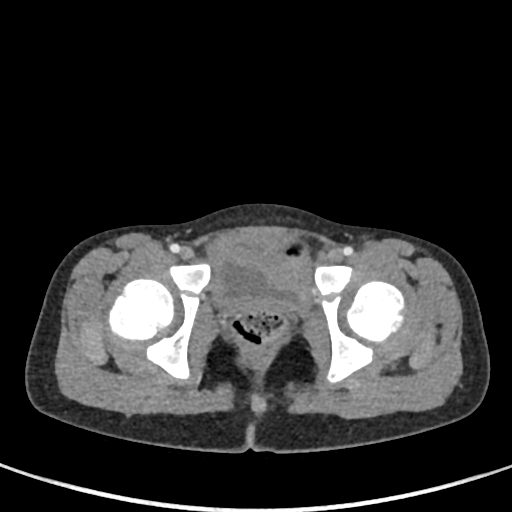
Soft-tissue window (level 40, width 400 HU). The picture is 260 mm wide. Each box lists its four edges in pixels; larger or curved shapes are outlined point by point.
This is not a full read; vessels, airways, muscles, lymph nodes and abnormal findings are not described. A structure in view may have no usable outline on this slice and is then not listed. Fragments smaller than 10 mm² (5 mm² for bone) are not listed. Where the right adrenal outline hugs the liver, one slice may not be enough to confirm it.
CT, axial slice, female aged 6, contrast given.
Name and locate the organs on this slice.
| Label | Position |
|---|---|
| Right femoral head | outline (137, 280) (150, 280) (160, 284) (169, 293) (172, 302) (170, 321) (167, 324) (159, 325) (155, 333) (146, 338) (130, 338) (121, 335) (114, 330) (110, 322) (110, 312) (115, 300) (123, 293) (125, 286); 7.4 cm² |
| Urinary bladder | outline (218, 252) (231, 252) (268, 263) (282, 277) (296, 283) (303, 290) (303, 305) (289, 307) (264, 302) (223, 305) (215, 303) (212, 299) (212, 291) (215, 277) (214, 257); 9.5 cm² |
| Rectum | left=230, top=310, right=288, bottom=362; 5.6 cm² |
| Uterus and cervix | left=233, top=304, right=268, bottom=310 |
| Small intestine | left=281, top=239, right=309, bottom=265; 1.5 cm² |
| Left femoral head | outline (370, 282) (382, 282) (393, 286) (398, 290) (403, 299) (403, 305) (398, 313) (403, 317) (401, 325) (380, 340) (371, 340) (358, 334) (350, 325) (347, 316) (347, 312) (354, 302) (358, 291); 6.6 cm² |
| Other bones | outline (183, 295) (196, 298) (197, 308) (187, 343) (186, 358) (188, 374) (186, 377) (175, 377) (148, 357) (148, 349) (159, 341) (171, 337) (181, 327) (184, 321); left=170, top=264, right=209, bottom=293; left=316, top=266, right=351, bottom=294; outline (336, 299) (339, 301) (336, 311) (336, 320) (339, 330) (344, 335) (369, 348) (371, 351) (371, 359) (368, 363) (342, 379) (332, 381) (328, 377) (332, 361) (332, 342) (323, 303) (326, 301) (331, 302) |
| Skin surface | outline (241, 204) (291, 206) (336, 222) (416, 236) (448, 252) (463, 268) (473, 286) (487, 340) (489, 381) (478, 406) (449, 425) (362, 447) (316, 453) (205, 453) (156, 447) (93, 433) (53, 419) (33, 405) (25, 384) (28, 349) (50, 280) (76, 245) (114, 228) (183, 222) |